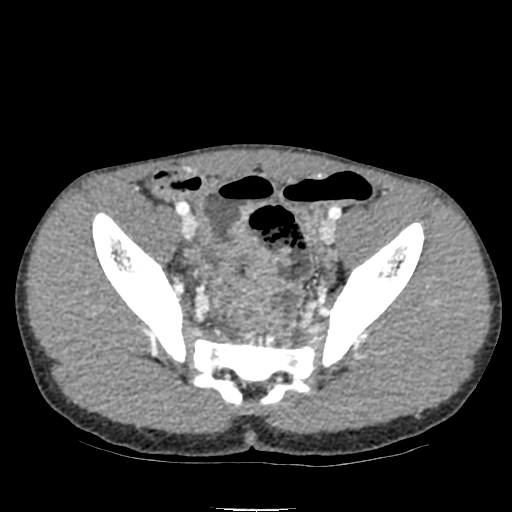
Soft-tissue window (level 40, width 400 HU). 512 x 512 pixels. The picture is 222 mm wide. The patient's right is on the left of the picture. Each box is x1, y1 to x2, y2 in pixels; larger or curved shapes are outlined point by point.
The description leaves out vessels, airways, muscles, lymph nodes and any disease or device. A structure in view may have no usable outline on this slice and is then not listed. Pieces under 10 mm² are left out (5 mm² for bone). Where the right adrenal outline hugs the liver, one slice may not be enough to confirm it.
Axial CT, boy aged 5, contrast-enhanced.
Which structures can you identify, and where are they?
Large bowel at x1=147 y1=167 x2=206 y2=204; x1=269 y1=284 x2=301 y2=343; outline [341, 169, 352, 170, 368, 179, 375, 189, 375, 195, 367, 203, 335, 203, 324, 212, 317, 225, 318, 241, 324, 253, 324, 260, 319, 261, 304, 224, 291, 209, 281, 203, 278, 195, 281, 187, 287, 184, 306, 177, 322, 178]. Small bowel: outline [250, 173, 269, 178, 273, 182, 277, 202, 292, 212, 302, 225, 311, 251, 312, 270, 304, 280, 269, 293, 266, 302, 268, 318, 264, 325, 240, 329, 213, 314, 191, 253, 198, 232, 194, 212, 208, 191, 210, 179, 232, 179]. The bone is at outline [99, 213, 108, 216, 161, 267, 181, 309, 181, 334, 185, 346, 183, 361, 174, 359, 166, 351, 155, 332, 129, 307, 107, 278, 96, 253, 92, 232, 94, 218]; outline [200, 339, 217, 344, 250, 343, 256, 347, 260, 345, 265, 348, 269, 346, 289, 350, 308, 346, 314, 352, 313, 369, 301, 381, 309, 389, 306, 392, 287, 389, 278, 401, 263, 403, 262, 399, 276, 385, 290, 385, 294, 381, 293, 374, 277, 370, 265, 379, 249, 380, 242, 378, 230, 367, 216, 365, 211, 370, 211, 377, 215, 380, 228, 380, 241, 395, 238, 404, 228, 402, 217, 389, 201, 387, 194, 383, 195, 378, 202, 373, 194, 366, 193, 358, 194, 344]; outline [416, 222, 422, 227, 424, 237, 419, 258, 407, 283, 345, 353, 325, 366, 322, 358, 329, 321, 334, 304, 351, 273]. The body surface (skin) is at outline [232, 144, 308, 148, 356, 166, 404, 174, 438, 187, 463, 210, 493, 265, 500, 292, 501, 317, 485, 367, 453, 414, 414, 437, 354, 455, 295, 457, 251, 452, 221, 457, 182, 457, 141, 453, 103, 441, 67, 420, 46, 400, 34, 379, 20, 336, 15, 287, 24, 250, 48, 207, 69, 184, 88, 172].